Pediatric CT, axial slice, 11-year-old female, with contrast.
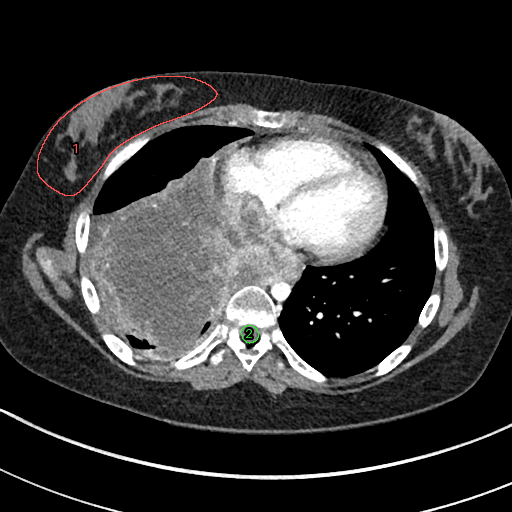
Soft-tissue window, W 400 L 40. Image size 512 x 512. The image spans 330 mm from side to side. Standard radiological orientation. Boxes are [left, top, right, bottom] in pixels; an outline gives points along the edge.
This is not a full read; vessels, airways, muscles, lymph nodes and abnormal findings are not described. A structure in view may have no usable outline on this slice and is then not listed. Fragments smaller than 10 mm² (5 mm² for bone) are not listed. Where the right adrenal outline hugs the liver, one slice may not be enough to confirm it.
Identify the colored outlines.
1: right breast
2: spinal canal
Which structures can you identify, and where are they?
- Right breast: outline 156,76 195,78 210,85 217,94 201,108 156,125 118,146 74,195 59,193 39,177 38,154 61,117 103,90
- Right lung: outline 190,126 241,128 249,133 225,143 210,155 201,156 191,168 178,177 169,179 159,190 111,211 94,211 106,182 136,153 164,134
- Heart: outline 282,132 328,136 351,142 367,151 379,166 387,192 385,216 378,235 357,258 331,265 306,261 282,244 255,201 233,207 216,198 213,172 218,152 248,136
- Spinal canal: outline 246,325 252,325 257,329 258,337 253,342 246,342 242,338 241,330
- Left lung: outline 370,148 382,153 416,188 433,229 435,273 431,291 415,325 397,347 364,371 348,376 331,376 313,367 293,349 280,328 279,318 292,289 308,266 330,267 351,262 366,254 385,233 388,185
- Esophagus: [288, 264, 300, 276]
- Left breast: outline 407,109 437,112 454,121 485,149 499,170 506,186 506,201 496,225 481,242 469,245 462,241 427,176 390,138 390,122
- Skeleton: outline 82,214 86,214 89,218 89,229 85,248 83,251 80,251 75,240 75,228 78,219; outline 83,278 87,279 92,284 97,295 99,307 95,312 92,312 85,302 81,288; outline 107,334 115,336 130,349 133,364 129,364 123,361 109,348 103,337; outline 140,140 146,141 132,154 122,160 109,174 106,175 106,169 111,161 130,144 133,144; outline 218,325 223,325 227,327 226,336 224,338 223,337 209,351 202,361 189,367 179,369 175,365 175,363 201,344; [212, 351, 223, 363]; outline 252,286 262,289 271,300 276,315 273,324 263,327 258,327 252,323 240,325 237,318 231,320 227,317 226,309 231,298 245,287; outline 233,329 237,329 239,339 244,344 244,347 241,348 239,351 243,354 249,354 251,356 257,355 259,353 257,349 254,349 254,347 260,340 262,334 264,333 269,337 271,347 268,348 257,359 249,371 244,367 234,350 227,343 229,339 229,333; outline 259,111 268,113 280,112 283,116 283,123 278,127 267,127 259,125 256,123 258,121 257,113; outline 275,330 278,330 281,333 281,335 288,343 288,345 304,362 317,371 324,378 322,381 316,381 301,374 290,364 286,355 272,340 272,333; outline 401,346 409,346 410,349 407,354 399,363 389,371 377,375 379,371 378,366 380,363; outline 381,146 387,148 397,155 410,168 415,176 415,179 414,180 402,170 384,153 380,147; outline 433,295 438,296 439,303 430,322 423,326 419,320 420,314 429,298; outline 440,231 442,231 445,234 448,246 448,258 444,267 441,269 437,265 434,243 435,232
- Outer skin contour: outline 192,71 271,74 382,92 453,119 488,151 510,185 511,319 487,366 461,396 410,417 353,429 290,435 224,433 161,423 90,399 33,373 1,347 1,204 12,191 40,139 66,110 102,88 151,74